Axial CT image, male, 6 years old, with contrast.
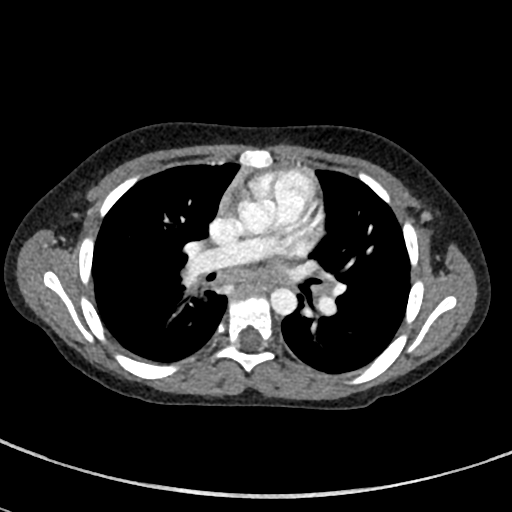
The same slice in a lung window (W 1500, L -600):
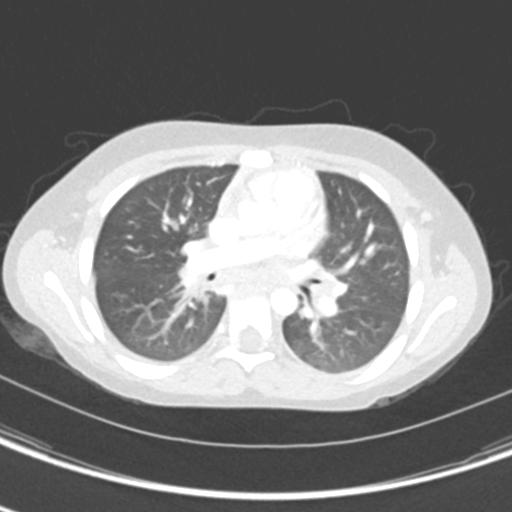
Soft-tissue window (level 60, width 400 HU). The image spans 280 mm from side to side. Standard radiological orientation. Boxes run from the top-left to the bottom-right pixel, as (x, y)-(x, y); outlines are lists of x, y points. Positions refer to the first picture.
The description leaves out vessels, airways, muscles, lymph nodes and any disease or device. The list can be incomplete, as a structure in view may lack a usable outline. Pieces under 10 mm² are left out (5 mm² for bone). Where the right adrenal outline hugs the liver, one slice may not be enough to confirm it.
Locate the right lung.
Outline (225, 164) (234, 164) (237, 168) (219, 198) (215, 214) (207, 223) (205, 235) (190, 239) (181, 247) (185, 261) (177, 272) (179, 282) (176, 286) (181, 290) (161, 332) (164, 333) (186, 307) (195, 308) (196, 302) (206, 305) (211, 293) (225, 299) (219, 321) (204, 343) (178, 359) (163, 361) (135, 353) (109, 329) (96, 299) (92, 264) (104, 219) (131, 188) (151, 176) (184, 166) with a hole (164, 211) (178, 223) (177, 230) (169, 225) (167, 230) (161, 226).
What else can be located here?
- Thymus: outline (245, 165) (251, 168) (251, 172) (235, 192) (222, 213) (219, 215) (218, 206) (225, 191) (240, 169)
- Heart: outline (277, 167) (301, 168) (312, 174) (321, 194) (323, 228) (317, 243) (309, 251) (295, 257) (268, 259) (253, 255) (242, 246) (234, 231) (230, 211) (234, 198) (252, 175)
- Vertebral canal: outline (248, 326) (252, 327) (258, 332) (261, 342) (259, 348) (250, 352) (243, 350) (239, 344) (240, 332)
- Esophagus: (261, 276)-(278, 291)
- Left lung: outline (319, 169) (337, 170) (359, 179) (390, 206) (401, 226) (411, 270) (405, 314) (394, 338) (370, 363) (342, 374) (323, 373) (301, 362) (285, 344) (280, 331) (282, 319) (299, 305) (309, 317) (334, 313) (336, 298) (344, 288) (310, 256) (324, 232) (323, 203) (316, 177)
- Bone: outline (48, 271) (52, 272) (57, 277) (65, 294) (72, 303) (77, 318) (81, 325) (92, 337) (91, 341) (84, 336) (76, 325) (67, 306) (61, 297) (44, 283) (44, 274); outline (86, 239) (90, 240) (92, 243) (92, 256) (89, 275) (87, 281) (84, 282) (80, 276) (79, 271) (79, 251) (83, 242); outline (82, 298) (87, 300) (95, 310) (102, 327) (103, 339) (97, 337) (88, 325) (81, 306); outline (133, 178) (136, 179) (135, 181) (102, 215) (100, 210) (108, 195) (125, 181); outline (118, 355) (137, 362) (142, 362) (150, 365) (173, 367) (175, 368) (175, 370) (164, 377) (143, 378) (124, 368) (116, 357); outline (230, 346) (233, 346) (238, 352) (244, 354) (257, 355) (269, 352) (273, 355) (273, 357) (271, 359) (266, 359) (257, 363) (248, 371) (238, 361) (233, 358) (227, 356) (219, 357) (217, 355) (219, 352); outline (252, 297) (258, 299) (263, 298) (268, 303) (270, 334) (266, 339) (264, 339) (258, 329) (251, 324) (248, 324) (238, 332) (235, 340) (232, 341) (230, 339) (229, 331) (231, 317) (230, 305) (234, 302) (237, 303) (240, 301) (245, 301); outline (247, 151) (267, 152) (269, 154) (270, 163) (262, 167) (256, 167) (243, 163) (241, 161) (241, 158) (242, 155); outline (401, 336) (405, 336) (405, 343) (399, 354) (386, 369) (374, 378) (367, 381) (353, 383) (355, 379) (368, 369) (377, 358) (395, 340); outline (360, 174) (368, 176) (375, 181) (386, 192) (389, 200) (386, 201) (382, 198) (367, 183) (360, 178); outline (406, 224) (409, 224) (413, 228) (416, 235) (418, 257) (415, 264) (413, 264) (410, 259) (410, 254) (404, 236) (403, 229); outline (417, 282) (420, 282) (423, 286) (422, 300) (418, 312) (415, 317) (409, 322) (407, 320) (407, 306) (409, 301) (409, 295) (412, 287); outline (448, 296) (453, 296) (455, 298) (455, 305) (450, 309) (443, 311) (439, 314) (430, 324) (421, 341) (412, 350) (409, 351) (408, 349) (415, 341) (431, 313)
- Body surface (skin): outline (164, 122) (239, 126) (337, 125) (374, 132) (395, 142) (437, 178) (473, 226) (490, 282) (489, 306) (480, 327) (454, 356) (427, 377) (398, 393) (354, 409) (158, 404) (122, 395) (91, 379) (70, 364) (46, 335) (14, 307) (1, 282) (1, 262) (25, 215) (77, 165) (126, 132)